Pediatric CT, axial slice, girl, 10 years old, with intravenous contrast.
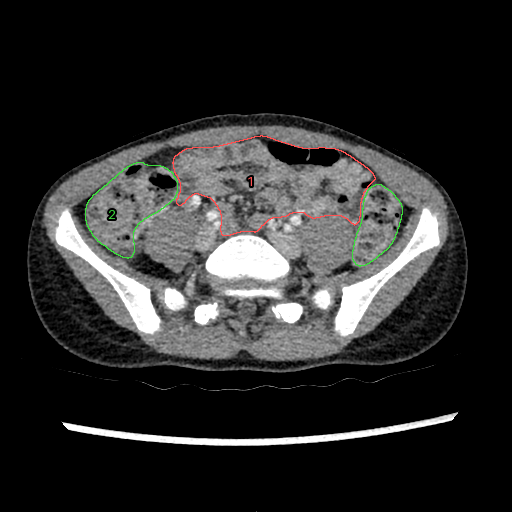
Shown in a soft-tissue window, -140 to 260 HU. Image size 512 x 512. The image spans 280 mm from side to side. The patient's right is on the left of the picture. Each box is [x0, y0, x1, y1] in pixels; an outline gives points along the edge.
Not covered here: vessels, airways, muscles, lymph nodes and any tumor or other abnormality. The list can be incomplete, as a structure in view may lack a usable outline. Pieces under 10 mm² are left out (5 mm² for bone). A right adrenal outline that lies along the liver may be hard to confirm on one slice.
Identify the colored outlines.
1: small bowel
2: large bowel
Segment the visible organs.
- Small bowel: outline 260,135 303,148 335,148 367,167 375,179 363,193 359,221 354,225 340,215 312,218 303,212 293,212 269,219 255,232 222,235 220,211 209,197 195,193 181,205 176,203 180,183 172,163 175,155 186,148 218,146
- Large bowel: outline 136,162 167,168 177,181 177,192 168,204 137,225 133,232 134,252 127,258 97,241 86,224 85,208 93,194 124,168; outline 375,184 381,184 395,195 401,203 402,214 397,232 389,247 369,263 359,266 352,259 352,250 362,218 364,197 367,190
- Bone: outline 65,210 68,211 80,237 102,261 149,289 151,304 160,320 159,327 155,331 146,333 140,330 107,278 89,262 56,241 55,234 59,224 58,220; outline 167,288 174,289 181,294 184,301 182,307 172,309 166,305 164,301 164,292; outline 215,302 217,304 217,314 215,317 211,317 204,324 198,323 195,320 195,309 199,305 213,304; outline 241,235 256,236 273,247 286,260 289,266 286,273 274,279 266,280 247,275 230,278 220,277 208,271 206,262 209,256 230,238; outline 251,289 275,289 279,293 279,295 276,297 261,294 252,296 241,296 237,294 226,293 227,290; outline 282,303 297,303 302,307 302,312 300,316 292,323 284,321 280,316 278,318 276,317 273,312 272,307 275,307 278,304; [314, 290, 330, 308]; outline 424,208 428,209 438,222 439,243 420,252 391,276 376,292 354,330 347,335 342,335 335,328 335,318 342,301 342,288 375,275 396,259 411,239
- Body surface (skin): outline 254,113 291,114 331,124 405,158 442,186 459,217 467,254 463,301 444,336 417,357 396,364 329,365 286,373 204,371 172,366 113,368 81,359 58,344 38,317 27,275 30,228 48,189 72,168 147,134 207,116